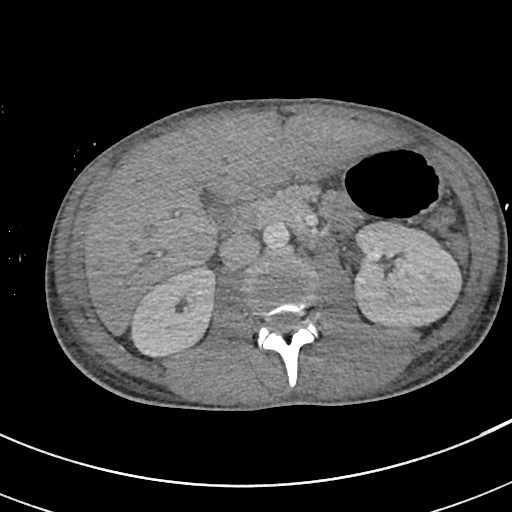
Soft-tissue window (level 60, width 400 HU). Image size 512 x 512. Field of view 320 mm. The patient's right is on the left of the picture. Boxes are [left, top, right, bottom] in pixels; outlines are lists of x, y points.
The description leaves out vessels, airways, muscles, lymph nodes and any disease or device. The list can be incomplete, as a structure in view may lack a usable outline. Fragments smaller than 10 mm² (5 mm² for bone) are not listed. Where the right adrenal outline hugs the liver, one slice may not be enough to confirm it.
CT, axial slice, boy, 16 years old, with contrast.
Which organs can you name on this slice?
Liver, right kidney, gallbladder, pancreas, small intestine, stomach, left kidney and large intestine.
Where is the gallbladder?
Outline 212,204 222,204 228,208 230,213 230,219 226,227 216,227 209,220 206,214 206,210.
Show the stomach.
Outline 390,148 419,150 439,170 443,183 441,197 434,208 415,219 378,220 368,217 350,203 342,188 342,175 351,164 367,154.
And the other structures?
- Liver: outline 274,112 287,117 315,115 380,124 403,131 415,139 364,153 327,178 286,185 248,201 224,203 203,188 197,197 207,221 216,232 214,251 203,264 174,273 147,289 136,302 123,333 113,334 92,303 84,250 88,224 118,163 136,146 168,132
- Right kidney: outline 194,268 208,269 214,274 213,303 205,331 194,345 181,351 161,357 144,355 136,348 131,333 139,301 160,282
- Pancreas: outline 308,183 318,184 321,191 319,195 308,201 313,212 304,215 302,218 308,227 309,232 307,235 295,235 284,220 272,221 259,230 253,228 250,208 254,201 283,188
- Small intestine: outline 316,235 325,235 332,238 334,244 331,249 324,252 316,253 308,249 299,241 300,238; outline 328,189 337,190 345,198 350,206 361,216 362,222 355,229 346,233 341,233 319,214 318,203 322,194
- Left kidney: outline 376,222 401,224 428,235 457,267 461,277 458,294 449,310 439,319 420,326 394,327 377,324 364,315 354,287 361,264 356,234
- Large intestine: outline 439,207 449,207 455,214 456,220 449,226 449,229 452,232 458,231 465,234 468,254 468,265 465,268 463,268 459,264 453,253 440,238 421,228 423,222 427,217
- Bones: outline 310,324 314,327 316,334 313,336 313,339 310,342 302,344 298,350 296,380 294,385 291,386 283,358 274,349 266,349 262,344 260,345 258,343 258,339 260,336 259,332 262,328 265,328 269,335 271,333 279,335 289,345 292,341 293,335 300,328 306,329; [270, 304, 303, 313]
- Skin surface: outline 248,98 330,98 391,110 452,139 480,166 503,205 505,285 487,334 450,372 423,387 378,401 348,405 287,405 253,411 210,411 149,405 126,399 93,381 66,355 50,323 44,275 54,220 76,177 104,150 164,116 212,102